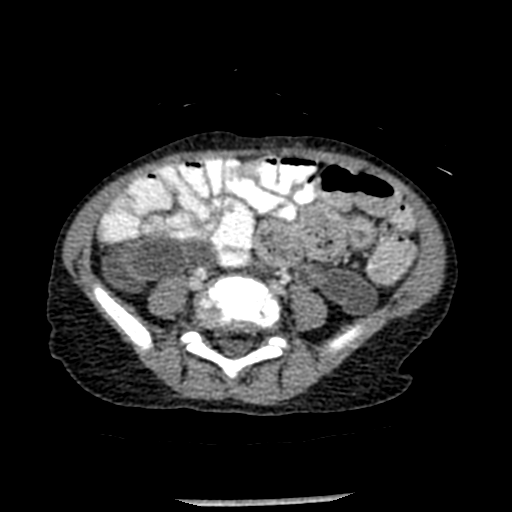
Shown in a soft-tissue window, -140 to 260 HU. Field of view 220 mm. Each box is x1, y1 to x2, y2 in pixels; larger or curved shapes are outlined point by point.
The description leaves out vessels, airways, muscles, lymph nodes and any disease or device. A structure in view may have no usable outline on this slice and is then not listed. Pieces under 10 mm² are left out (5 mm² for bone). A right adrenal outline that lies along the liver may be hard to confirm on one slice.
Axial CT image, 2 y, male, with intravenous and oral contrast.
Anatomy:
Small bowel: outline [284, 153, 381, 174, 404, 193, 415, 214, 417, 227, 412, 233, 406, 233, 384, 220, 377, 228, 375, 241, 354, 251, 349, 244, 344, 215, 325, 201, 312, 201, 302, 205, 293, 219, 278, 215, 261, 217, 252, 232, 252, 260, 249, 265, 239, 268, 222, 266, 199, 242, 188, 238, 147, 234, 114, 243, 95, 240, 98, 221, 111, 199, 151, 166, 200, 155]. The large bowel is at outline [317, 202, 327, 204, 343, 216, 346, 223, 346, 246, 343, 253, 327, 261, 307, 259, 288, 267, 258, 267, 252, 251, 253, 236, 258, 223, 266, 217, 293, 221, 298, 217, 301, 208]; outline [384, 222, 387, 222, 396, 230, 405, 234, 417, 248, 417, 255, 411, 267, 402, 279, 390, 290, 378, 286, 366, 273, 368, 259, 378, 239, 379, 228]. Bone: outline [97, 287, 102, 289, 110, 298, 144, 327, 148, 332, 150, 338, 150, 345, 147, 348, 143, 349, 140, 345, 134, 342, 105, 310, 96, 298, 94, 291]; outline [192, 331, 199, 335, 201, 341, 208, 348, 230, 360, 243, 358, 252, 352, 268, 345, 269, 340, 273, 337, 279, 337, 283, 339, 285, 341, 285, 346, 280, 349, 282, 352, 279, 355, 260, 359, 247, 364, 239, 369, 233, 377, 231, 377, 215, 361, 194, 353, 186, 348, 188, 344, 181, 338, 184, 334]; outline [234, 276, 251, 278, 267, 288, 279, 308, 278, 317, 271, 325, 262, 326, 253, 321, 233, 318, 228, 322, 222, 322, 204, 309, 200, 303, 203, 294, 218, 280]; x1=330 y1=327 x2=358 y2=348. Body surface (skin): outline [210, 131, 258, 136, 317, 136, 349, 144, 408, 178, 437, 207, 455, 248, 455, 292, 441, 323, 411, 356, 406, 383, 396, 396, 349, 411, 275, 416, 137, 408, 114, 404, 92, 395, 56, 359, 48, 335, 48, 283, 56, 241, 73, 208, 94, 185, 124, 164, 175, 140].